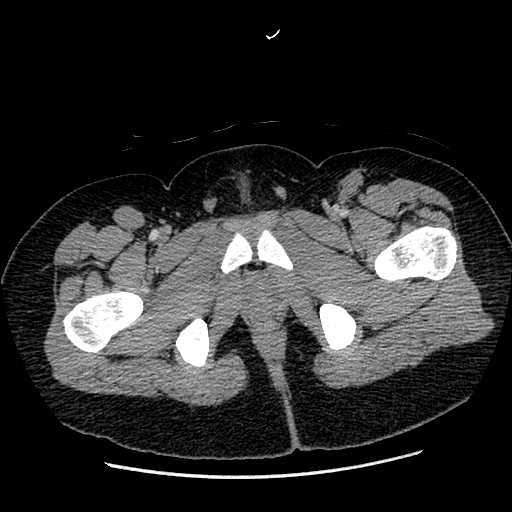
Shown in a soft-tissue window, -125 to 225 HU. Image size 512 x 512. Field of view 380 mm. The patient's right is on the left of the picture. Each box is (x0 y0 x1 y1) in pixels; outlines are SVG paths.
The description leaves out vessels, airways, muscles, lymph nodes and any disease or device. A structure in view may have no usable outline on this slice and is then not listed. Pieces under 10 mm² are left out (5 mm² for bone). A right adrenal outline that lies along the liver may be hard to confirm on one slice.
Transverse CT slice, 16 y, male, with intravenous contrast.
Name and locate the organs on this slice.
- Right proximal femur: outline M117 292L133 294L142 301V309L139 315L113 333L106 344L97 351L85 350L76 345L66 333L65 317L78 304L90 298Z
- Left proximal femur: outline M423 228L447 229L455 240V263L448 275L441 280L424 275L402 280H391L380 276L375 270L378 258L395 243Z
- Other bones: (176 318 209 366); (222 235 251 271); outline M265 231H267L283 249L291 262V267L289 269L260 258L258 254V243L260 237Z; (320 304 355 349)
- Skin surface: outline M250 144L280 146L315 162L343 152L391 146L444 162L475 185L511 240L510 293L493 349L475 386L458 407L412 431L360 447L296 451L273 459H176L131 451L71 429L53 411L36 386L12 332L1 292V273L17 243L46 210L81 186L125 174H147L167 180L200 156Z